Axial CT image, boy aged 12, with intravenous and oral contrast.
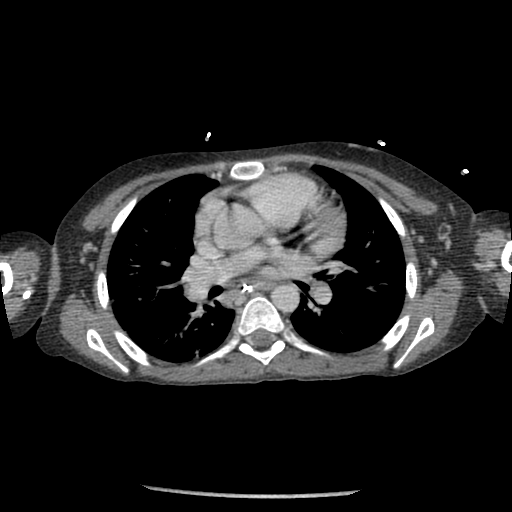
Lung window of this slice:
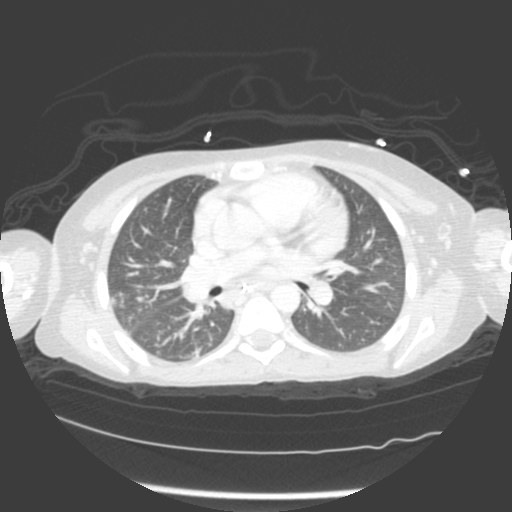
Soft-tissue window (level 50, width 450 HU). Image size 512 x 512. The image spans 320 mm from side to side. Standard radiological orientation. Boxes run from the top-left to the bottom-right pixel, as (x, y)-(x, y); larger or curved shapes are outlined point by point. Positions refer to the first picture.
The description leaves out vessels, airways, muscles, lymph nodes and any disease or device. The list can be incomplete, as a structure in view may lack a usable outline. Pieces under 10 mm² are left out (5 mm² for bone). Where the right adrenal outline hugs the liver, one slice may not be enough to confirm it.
Anatomy:
| Organ or tissue | Where |
|---|---|
| Right lung | outline (188, 174) (201, 174) (215, 181) (216, 185) (199, 198) (193, 215) (193, 252) (185, 268) (175, 282) (160, 287) (180, 286) (183, 296) (194, 305) (183, 328) (185, 330) (207, 312) (206, 307) (213, 308) (217, 303) (234, 314) (227, 334) (215, 348) (202, 355) (196, 350) (186, 361) (168, 361) (143, 349) (116, 318) (114, 300) (108, 291) (108, 260) (118, 232) (136, 205) (160, 186); 54.0 cm² |
| Heart | outline (284, 170) (313, 174) (338, 194) (346, 217) (345, 237) (340, 248) (321, 265) (288, 277) (227, 280) (213, 274) (194, 245) (194, 222) (200, 200) (217, 188) (253, 182); 52.8 cm² |
| Esophagus | (231, 280)-(265, 295); 1.5 cm² |
| Spinal canal | (252, 329)-(271, 347) |
| Left lung | outline (320, 166) (346, 176) (376, 200) (397, 234) (403, 253) (405, 290) (401, 309) (393, 324) (375, 342) (354, 351) (332, 351) (311, 343) (295, 329) (290, 318) (302, 301) (319, 316) (334, 295) (330, 280) (346, 270) (358, 272) (335, 258) (346, 243) (348, 212) (342, 196) (317, 172) (316, 168); 41.8 cm² |
| Bones | (1, 262)-(13, 294); outline (90, 329) (94, 330) (99, 335) (105, 348) (110, 355) (116, 361) (124, 366) (127, 369) (127, 371) (124, 371) (112, 359) (102, 352) (91, 348) (88, 345) (87, 332); (97, 273)-(108, 307); outline (134, 199) (135, 203) (122, 223) (115, 231) (112, 231) (112, 224) (116, 216); outline (116, 332) (120, 332) (123, 334) (145, 354) (147, 365) (135, 360) (125, 351) (117, 340) (115, 334); outline (235, 335) (238, 337) (238, 339) (236, 343) (228, 351) (221, 356) (209, 359) (201, 363) (205, 358) (229, 345) (232, 338); (231, 162)-(263, 179); outline (256, 297) (264, 298) (275, 308) (283, 324) (283, 327) (285, 329) (289, 329) (302, 344) (321, 353) (304, 350) (294, 345) (286, 339) (282, 328) (276, 331) (270, 331) (264, 327) (257, 327) (249, 333) (241, 333) (238, 328) (240, 326) (244, 308) (249, 301); outline (278, 340) (281, 340) (284, 346) (282, 350) (273, 356) (266, 364) (252, 355) (244, 353) (239, 348) (241, 344) (246, 343) (254, 351) (262, 353) (270, 350) (272, 345); outline (380, 200) (383, 200) (395, 212) (401, 221) (404, 229) (403, 235) (398, 232) (388, 217); outline (405, 316) (408, 317) (408, 324) (405, 331) (391, 347) (385, 349) (386, 344) (383, 341) (384, 337) (394, 325); outline (426, 317) (430, 318) (433, 323) (433, 332) (422, 338) (406, 354) (402, 361) (396, 367) (394, 365) (406, 352) (413, 341) (421, 322); (406, 263)-(416, 297); (501, 241)-(510, 271) |
| Skin surface | outline (310, 141) (349, 142) (381, 148) (434, 178) (471, 206) (496, 210) (507, 216) (511, 234) (511, 282) (510, 298) (503, 312) (479, 324) (451, 351) (400, 375) (216, 385) (164, 385) (113, 379) (52, 355) (42, 349) (32, 335) (13, 329) (1, 299) (1, 235) (25, 231) (51, 236) (69, 210) (96, 182) (138, 158) (171, 152) (242, 150) |